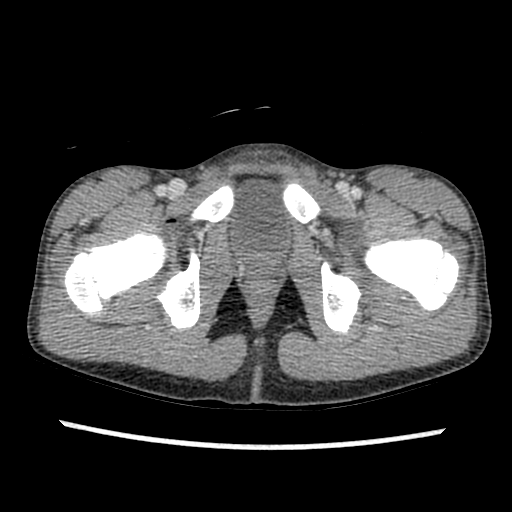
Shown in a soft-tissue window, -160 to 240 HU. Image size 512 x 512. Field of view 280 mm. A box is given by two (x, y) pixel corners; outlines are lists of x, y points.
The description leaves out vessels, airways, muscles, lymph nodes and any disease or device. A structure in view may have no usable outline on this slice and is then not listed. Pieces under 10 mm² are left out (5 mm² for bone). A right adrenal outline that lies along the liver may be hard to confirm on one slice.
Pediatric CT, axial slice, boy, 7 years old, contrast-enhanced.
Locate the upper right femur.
Outline (136, 235) (153, 236) (162, 243) (165, 255) (161, 266) (151, 276) (107, 297) (99, 313) (91, 314) (81, 310) (71, 298) (66, 286) (66, 276) (74, 259) (87, 250) (112, 245).
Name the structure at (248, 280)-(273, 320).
Rectum.
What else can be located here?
Bladder: outline (250, 181) (266, 181) (277, 186) (291, 223) (291, 244) (287, 258) (280, 266) (266, 271) (245, 268) (237, 260) (231, 243) (231, 219) (236, 193) (240, 185)
Upper left femur: outline (398, 241) (435, 242) (444, 247) (454, 258) (458, 269) (456, 280) (446, 299) (436, 308) (426, 309) (410, 291) (382, 277) (368, 264) (367, 256) (373, 248)
Remaining bones: (157, 254)-(200, 328); (193, 186)-(232, 222); (284, 184)-(318, 223); (321, 263)-(360, 333)
Body surface (skin): outline (250, 143) (284, 144) (341, 167) (414, 166) (439, 174) (456, 186) (477, 218) (485, 251) (491, 325) (480, 355) (458, 371) (390, 393) (341, 404) (285, 407) (167, 399) (73, 371) (36, 352) (28, 336) (27, 315) (38, 247) (48, 214) (66, 188) (82, 176) (102, 168) (118, 165) (181, 168) (228, 148)